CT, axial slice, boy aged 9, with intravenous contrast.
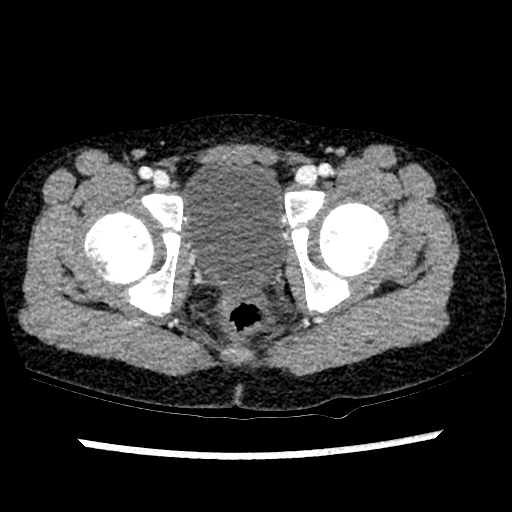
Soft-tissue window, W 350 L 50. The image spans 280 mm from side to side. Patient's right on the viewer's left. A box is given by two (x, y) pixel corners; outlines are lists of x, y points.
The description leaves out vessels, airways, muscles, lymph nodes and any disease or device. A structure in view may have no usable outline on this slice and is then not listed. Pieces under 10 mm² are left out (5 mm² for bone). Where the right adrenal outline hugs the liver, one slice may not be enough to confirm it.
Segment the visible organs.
[{"structure": "right femoral head", "location": ["outline (116, 212) (136, 218) (147, 229) (152, 241) (150, 266) (141, 276) (127, 283) (115, 283) (103, 278) (94, 268) (84, 248) (84, 240) (94, 223)"]},
{"structure": "urinary bladder", "location": ["outline (211, 163) (259, 165) (271, 168) (277, 174) (284, 263) (266, 282) (256, 287) (240, 291) (217, 288) (206, 277) (195, 255) (186, 218) (184, 187) (195, 170)"]},
{"structure": "rectum", "location": ["outline (255, 289) (264, 290) (273, 302) (277, 314) (276, 326) (269, 335) (258, 342) (251, 344) (230, 343) (216, 329) (213, 318) (214, 305) (223, 292) (240, 293)"]},
{"structure": "left femoral head", "location": ["outline (347, 203) (358, 203) (372, 208) (381, 216) (387, 227) (387, 237) (376, 252) (373, 266) (355, 275) (344, 275) (332, 269) (322, 256) (319, 241) (320, 230) (330, 212)"]},
{"structure": "other bones", "location": ["outline (169, 231) (177, 234) (180, 242) (175, 266) (171, 304) (168, 311) (159, 315) (153, 315) (133, 305) (130, 302) (128, 290) (146, 276) (154, 274) (162, 268) (167, 257) (166, 246) (162, 236)", "(142, 194)-(183, 230)", "(285, 190)-(324, 227)", "outline (302, 227) (306, 228) (308, 231) (306, 250) (307, 258) (311, 264) (316, 269) (326, 270) (347, 282) (349, 295) (326, 311) (310, 309) (306, 301) (302, 270) (292, 240) (292, 232)"]},
{"structure": "outer skin contour", "location": ["outline (219, 114) (260, 114) (317, 126) (374, 132) (428, 150) (447, 162) (467, 184) (485, 216) (507, 285) (505, 311) (491, 344) (465, 365) (402, 391) (365, 399) (339, 399) (311, 409) (283, 412) (150, 405) (75, 387) (33, 371) (18, 349) (1, 299) (1, 213) (19, 177) (41, 156) (81, 140)"]}]